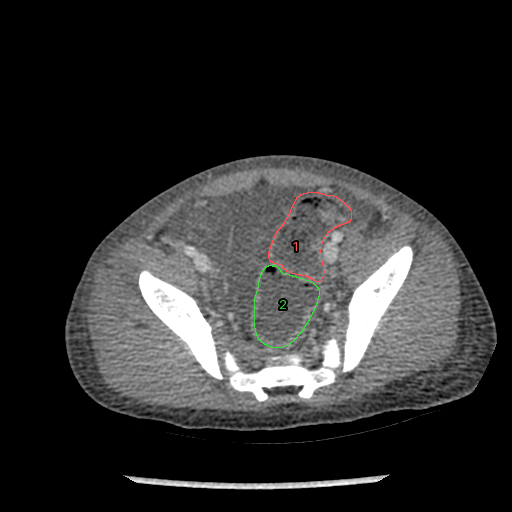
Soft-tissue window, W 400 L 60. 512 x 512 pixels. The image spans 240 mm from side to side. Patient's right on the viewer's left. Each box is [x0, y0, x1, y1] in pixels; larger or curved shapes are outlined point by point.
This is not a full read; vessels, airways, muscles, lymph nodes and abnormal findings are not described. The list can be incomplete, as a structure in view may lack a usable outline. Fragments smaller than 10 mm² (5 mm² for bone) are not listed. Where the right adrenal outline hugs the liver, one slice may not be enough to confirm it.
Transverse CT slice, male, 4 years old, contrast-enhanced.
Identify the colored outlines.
1: large intestine
2: rectum
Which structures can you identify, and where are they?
The rectum is at outline 268,265 277,266 283,273 309,280 319,289 317,303 308,322 297,337 283,347 264,344 258,339 254,328 254,297 260,274; about 8.8 cm² on this slice. Large intestine: outline 307,192 336,196 351,210 350,221 329,231 323,239 320,251 324,272 319,281 286,271 280,264 273,263 268,258 273,237 287,217 296,197; about 9.6 cm² on this slice. The skeleton is at outline 144,271 182,291 196,303 211,328 210,333 214,342 217,364 222,376 220,379 202,367 188,345 147,304 139,287 139,277; outline 332,339 335,340 339,352 339,364 330,368 334,374 333,381 316,388 308,398 299,395 304,387 302,384 288,384 271,387 263,386 261,389 267,397 260,401 251,391 240,391 230,382 230,378 235,373 226,366 225,357 227,352 234,359 238,367 237,370 244,374 254,374 267,367 291,365 293,363 290,361 290,357 297,357 299,359 297,364 312,372 325,366 323,364 325,346; outline 405,246 408,246 412,252 408,272 381,316 363,355 353,368 344,371 344,346 349,324 349,304 353,294 390,257. Outer skin contour at outline 274,154 316,157 365,172 419,203 446,227 473,269 495,325 491,354 469,392 435,407 387,413 348,423 284,431 238,432 187,429 129,417 101,406 84,391 68,360 65,325 76,286 100,242 137,208 178,182 225,162.